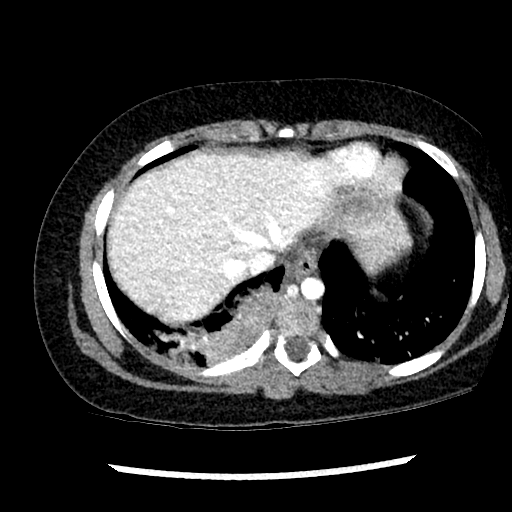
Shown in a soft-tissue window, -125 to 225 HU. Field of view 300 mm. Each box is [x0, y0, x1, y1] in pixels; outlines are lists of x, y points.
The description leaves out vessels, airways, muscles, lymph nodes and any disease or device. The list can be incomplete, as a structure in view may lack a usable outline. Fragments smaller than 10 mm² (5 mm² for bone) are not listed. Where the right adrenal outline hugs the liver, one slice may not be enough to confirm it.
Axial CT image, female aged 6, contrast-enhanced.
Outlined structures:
Vertebral canal: [284, 336, 311, 362]. Right lung: outline 109,281 112,282 118,292 134,308 145,317 150,318 155,322 155,324 150,327 144,335 137,335 132,331 130,323 136,320 133,317 131,317 126,322 120,316 108,289. Left lung at outline 400,144 426,154 455,183 473,235 473,274 467,300 457,322 438,343 429,343 429,347 417,355 406,348 405,355 400,358 392,356 387,359 380,350 376,354 369,351 359,357 343,351 322,322 326,283 320,259 328,249 337,246 344,250 361,275 364,287 361,291 353,291 355,299 351,302 353,317 359,323 355,330 359,340 366,339 363,331 368,317 366,308 395,308 418,284 436,246 438,222 432,210 406,189 405,183 414,164 400,150 with a hole 431,309 434,311 430,317 432,321 426,329 421,329 421,318 with a hole 390,322 401,332 407,328 416,340 407,336 398,348 395,345 397,338 387,327. Heart: outline 358,139 369,139 386,146 396,152 407,164 408,169 402,179 400,196 396,203 380,203 349,194 343,187 336,168 321,155 327,149. Esophagus: [293, 254, 316, 276]. The liver is at outline 276,152 303,152 319,158 332,166 341,187 352,198 397,209 409,230 410,246 385,267 369,274 342,237 330,231 310,229 289,245 272,267 240,280 213,308 186,322 161,319 120,289 109,266 109,229 116,206 136,180 186,156. Spleen at [370, 286, 388, 301]. The bone is at outline 95,262 100,267 111,305 121,330 123,332 122,334 111,322 99,300 93,280 92,271 92,267; outline 109,191 113,192 112,206 105,225 101,232 98,234 96,232 95,227 95,215 97,208 101,203 103,197; outline 165,141 168,141 170,143 172,148 170,151 156,157 143,165 141,165 138,162 144,154; outline 266,330 269,332 269,343 254,364 227,374 203,374 205,370 224,362 227,359 229,360 249,349; outline 279,336 283,337 283,348 289,361 294,363 304,362 307,359 307,355 313,344 317,347 320,353 320,358 315,363 302,370 298,375 295,375 282,364 274,354 274,350 276,348; [279, 129, 292, 136]; [324, 336, 336, 355]; outline 435,352 440,352 439,357 433,363 423,369 407,375 393,375 390,373 390,370 400,364; outline 418,142 429,144 444,153 453,164 457,175 453,175 446,170 422,149 418,145; [472, 234, 485, 303]. The body surface (skin) is at outline 299,78 354,78 407,88 448,107 465,119 481,137 510,213 511,271 510,299 493,349 478,380 460,395 404,411 331,423 268,425 254,429 159,425 102,411 88,404 68,386 50,359 34,304 36,243 44,215 60,182 101,130 149,98 210,83.